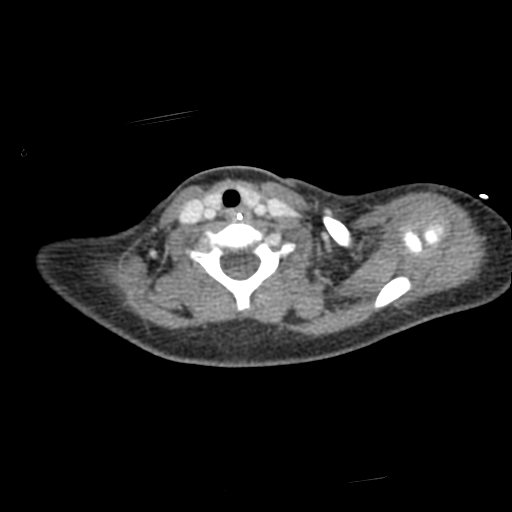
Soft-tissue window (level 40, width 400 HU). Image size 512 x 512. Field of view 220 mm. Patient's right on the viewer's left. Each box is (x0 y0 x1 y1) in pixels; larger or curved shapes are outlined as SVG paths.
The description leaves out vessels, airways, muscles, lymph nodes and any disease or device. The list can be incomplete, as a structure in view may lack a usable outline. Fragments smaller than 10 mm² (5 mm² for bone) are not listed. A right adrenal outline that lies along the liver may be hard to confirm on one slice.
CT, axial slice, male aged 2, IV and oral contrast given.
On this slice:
The spinal canal is at outline M236 251L249 252L253 254L258 261V265L255 272L248 278L243 280H237L229 277L221 268L220 263L222 258L225 255Z. The esophagus is at (226 207 251 222). Bones at outline M240 223L251 226L261 234V238L237 247L214 244L221 252L219 256L221 270L234 280H246L258 270L261 260L255 250L259 245L266 243L273 252H279L287 244L293 246L290 251L278 255L276 268L250 293L249 305L243 309L238 308L234 294L210 275L191 255L192 252L209 253L213 249L207 232L216 234L230 224Z; (324 217 348 245); outline M399 277H404L407 279L409 282V288L401 295L386 304L376 306V299L382 288L392 280Z; (404 232 421 251); (425 229 437 243). The skin surface is at outline M227 166L259 168L344 193L408 183H435L476 195L510 222V289L478 307L428 321L334 357L279 366L214 367L172 361L129 343L76 309L47 281L41 259L49 247L66 240L102 236L121 230L138 220L188 178Z.